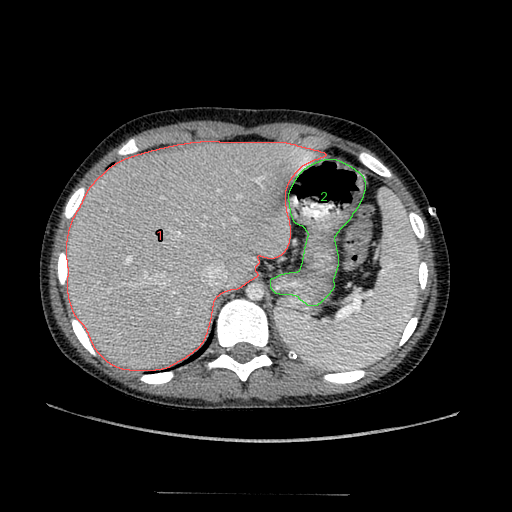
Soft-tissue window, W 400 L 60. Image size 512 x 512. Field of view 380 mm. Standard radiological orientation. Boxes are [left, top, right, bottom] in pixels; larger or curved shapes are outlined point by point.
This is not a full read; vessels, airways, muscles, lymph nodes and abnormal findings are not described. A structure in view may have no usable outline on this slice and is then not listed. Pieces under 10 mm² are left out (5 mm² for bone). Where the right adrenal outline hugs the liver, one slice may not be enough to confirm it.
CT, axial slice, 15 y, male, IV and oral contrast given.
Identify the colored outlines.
1: liver
2: stomach
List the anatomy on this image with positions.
[{"structure": "vertebral canal", "location": ["[229, 342, 256, 363]"]},
{"structure": "liver", "location": ["outline 200,141 286,142 326,155 303,165 287,185 285,205 290,225 287,248 274,258 259,255 256,277 216,297 207,333 200,346 166,368 129,370 116,367 96,351 68,299 66,241 72,218 89,187 115,163 151,150"]},
{"structure": "spleen", "location": ["outline 381,186 401,200 416,242 417,294 411,315 395,348 375,364 342,371 312,367 282,341 274,321 274,307 283,306 324,320 350,316 360,309 369,298 379,273 383,221 377,192"]},
{"structure": "stomach", "location": ["outline 324,159 339,160 358,171 364,178 365,190 358,207 334,237 338,266 333,289 317,305 307,305 295,295 275,293 270,287 270,279 300,268 308,234 292,219 288,193 304,168"]},
{"structure": "large bowel", "location": ["[343, 202, 374, 272]"]},
{"structure": "bone", "location": ["[57, 253, 67, 283]", "outline 80,188 83,188 84,194 78,207 74,213 68,218 65,215 65,208 70,198", "outline 73,320 76,320 83,328 94,351 94,354 84,347 78,339 72,327", "[119, 139, 137, 154]", "[141, 372, 172, 384]", "outline 222,354 225,354 238,363 242,364 264,354 268,357 271,363 269,365 263,365 255,368 250,372 245,380 242,380 233,370 226,367 210,367 208,365", "[217, 300, 268, 347]", "[324, 370, 364, 384]", "outline 363,153 375,158 388,170 390,175 380,175 369,168 360,158 360,155", "outline 413,317 417,319 415,328 410,336 400,345 399,343 403,331 408,322", "[409, 213, 424, 238]", "[418, 262, 428, 288]"]},
{"structure": "body surface (skin)", "location": ["outline 179,108 300,110 335,116 375,134 404,164 439,220 449,260 449,291 445,312 431,345 400,381 379,393 322,407 180,409 147,403 119,393 90,377 62,352 48,327 40,293 42,242 52,210 74,172 109,134 135,118"]}]